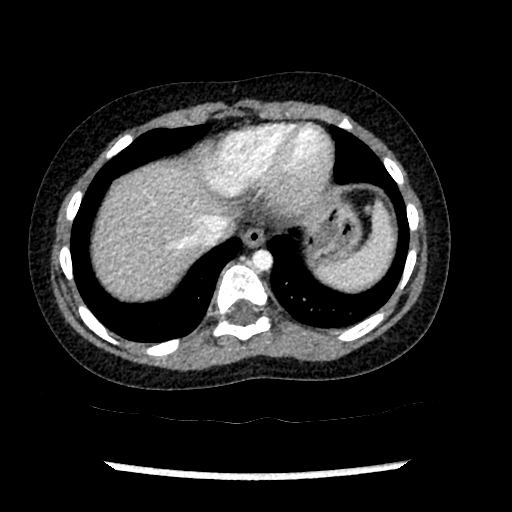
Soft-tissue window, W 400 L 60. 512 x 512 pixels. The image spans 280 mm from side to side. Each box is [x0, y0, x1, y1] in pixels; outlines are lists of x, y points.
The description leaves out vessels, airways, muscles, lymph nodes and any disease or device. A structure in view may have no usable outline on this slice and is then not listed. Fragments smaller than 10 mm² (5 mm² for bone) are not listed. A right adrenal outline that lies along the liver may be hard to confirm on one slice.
CT, axial slice, male aged 4, IV contrast given.
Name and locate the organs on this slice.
Right lung at outline 203,124 208,129 190,145 164,153 114,177 91,219 87,234 89,267 98,286 119,304 138,306 164,301 178,290 203,256 233,238 238,242 237,252 217,275 203,316 188,333 160,341 128,339 103,323 80,293 70,250 74,219 100,169 141,135 157,128 172,130. Liver: outline 195,148 198,149 196,168 201,180 215,193 244,207 236,230 197,256 164,295 140,301 116,297 101,282 92,255 95,223 110,186 128,172. Heart at outline 282,121 318,124 333,142 334,160 329,183 323,198 314,207 299,215 284,215 247,199 218,193 202,179 197,159 200,150 211,139 236,128. The spinal canal is at [232, 303, 254, 325]. The esophagus is at [244, 227, 265, 246]. The left lung is at outline 332,127 344,130 361,141 391,177 405,207 409,238 401,274 383,304 344,325 311,325 297,319 280,302 272,288 274,255 268,245 274,237 286,236 290,240 289,247 311,279 343,296 358,296 379,284 394,263 400,239 398,213 383,187 361,179 342,183 336,178 336,140. Stomach at outline 332,198 342,198 355,209 361,225 361,236 355,247 343,257 312,266 305,253 304,235 317,210. Spleen: outline 378,198 389,214 394,235 392,255 384,273 371,286 358,292 343,291 320,280 316,276 319,267 345,258 364,244 371,230 372,211. The bones are at [59, 247, 71, 278]; [66, 191, 81, 219]; outline 81,306 91,313 105,329 106,333 116,343 104,339 84,322 79,312; [106, 135, 131, 157]; [147, 340, 178, 356]; outline 263,316 268,319 269,328 265,331 255,333 246,339 240,339 231,334 214,334 215,329 223,321 233,325 246,326 254,324; [217, 265, 266, 313]; [339, 118, 351, 128]; outline 377,314 383,315 381,320 363,335 349,341 342,340 339,338 345,331; [384, 158, 403, 183]; [400, 250, 416, 288]; [407, 204, 418, 229]. The skin surface is at outline 296,71 342,76 377,92 407,121 433,164 447,208 450,247 443,294 425,333 393,361 372,371 340,379 251,379 215,387 158,390 116,383 82,366 61,345 46,322 33,290 28,263 32,209 46,170 62,143 96,110 138,90 175,82 239,80.